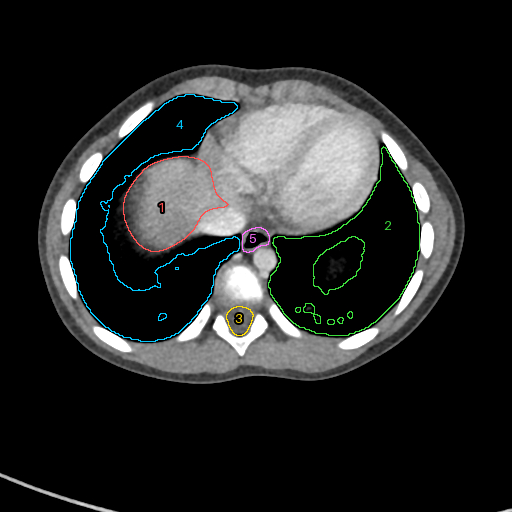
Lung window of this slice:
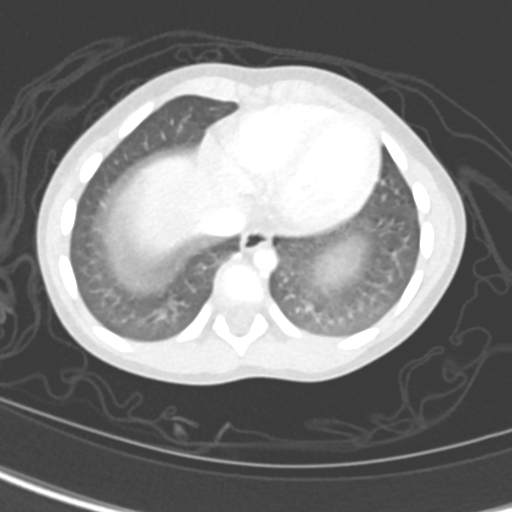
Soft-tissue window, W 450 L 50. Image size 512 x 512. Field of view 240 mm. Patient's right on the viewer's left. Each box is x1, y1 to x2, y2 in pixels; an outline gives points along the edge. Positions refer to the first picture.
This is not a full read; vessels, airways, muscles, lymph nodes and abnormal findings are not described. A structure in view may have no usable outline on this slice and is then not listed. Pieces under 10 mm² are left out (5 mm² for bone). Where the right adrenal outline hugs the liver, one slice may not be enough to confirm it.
Transverse CT slice, girl, 5 years old, with contrast.
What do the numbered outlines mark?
1: liver
2: left lung
3: spinal canal
4: right lung
5: esophagus
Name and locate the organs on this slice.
The right lung is at outline [185, 94, 234, 102, 237, 108, 212, 123, 192, 149, 161, 153, 142, 163, 131, 175, 124, 177, 125, 181, 113, 190, 110, 200, 100, 203, 105, 210, 108, 209, 105, 226, 100, 231, 109, 259, 121, 282, 133, 290, 144, 290, 160, 286, 155, 270, 177, 254, 191, 254, 198, 248, 233, 236, 239, 239, 239, 248, 219, 263, 211, 293, 189, 323, 170, 337, 140, 341, 111, 331, 90, 312, 78, 290, 70, 261, 70, 238, 78, 201, 102, 161, 155, 110]. Liver at outline [178, 156, 204, 161, 210, 168, 216, 193, 228, 204, 206, 211, 181, 241, 163, 250, 150, 251, 139, 245, 128, 230, 123, 214, 124, 197, 144, 168]. Heart: outline [288, 102, 322, 104, 359, 118, 372, 131, 378, 149, 375, 178, 362, 204, 333, 224, 302, 233, 282, 231, 228, 201, 219, 193, 214, 176, 216, 157, 231, 124, 257, 106]. The spinal canal is at x1=226 y1=306 x2=253 y2=335. Esophagus at x1=242 y1=227 x2=269 y2=252. Left lung at outline [383, 146, 407, 183, 417, 211, 419, 250, 413, 272, 399, 298, 364, 329, 348, 335, 328, 335, 299, 327, 283, 313, 270, 294, 270, 275, 280, 261, 273, 238, 324, 235, 353, 218, 380, 179] with a hole [352, 236, 364, 243, 360, 267, 354, 276, 325, 294, 313, 284, 313, 265, 327, 249]. The skeleton is at x1=59 y1=256 x2=76 y2=297; x1=61 y1=200 x2=75 y2=234; x1=80 y1=153 x2=101 y2=181; x1=93 y1=326 x2=131 y2=351; x1=119 y1=103 x2=151 y2=136; x1=178 y1=305 x2=209 y2=340; outline [258, 314, 265, 320, 267, 326, 261, 334, 248, 344, 242, 355, 240, 355, 228, 341, 219, 335, 213, 327, 216, 318, 220, 315, 223, 317, 228, 327, 228, 331, 233, 336, 241, 338, 249, 333, 255, 317]; x1=226 y1=268 x2=261 y2=299; x1=270 y1=305 x2=300 y2=336; x1=339 y1=328 x2=377 y2=349; x1=382 y1=133 x2=406 y2=169; outline [419, 270, 422, 272, 422, 278, 415, 293, 406, 306, 400, 312, 396, 313, 395, 312, 406, 288, 415, 273]; x1=413 y1=183 x2=429 y2=212; x1=420 y1=222 x2=434 y2=257. The outer skin contour is at outline [209, 64, 244, 68, 311, 68, 344, 78, 367, 91, 397, 116, 430, 152, 453, 185, 464, 220, 463, 242, 455, 269, 421, 322, 397, 344, 370, 361, 323, 379, 256, 376, 213, 383, 170, 381, 142, 375, 103, 359, 79, 342, 58, 314, 42, 272, 38, 225, 46, 192, 60, 164, 78, 140, 129, 95, 168, 73].